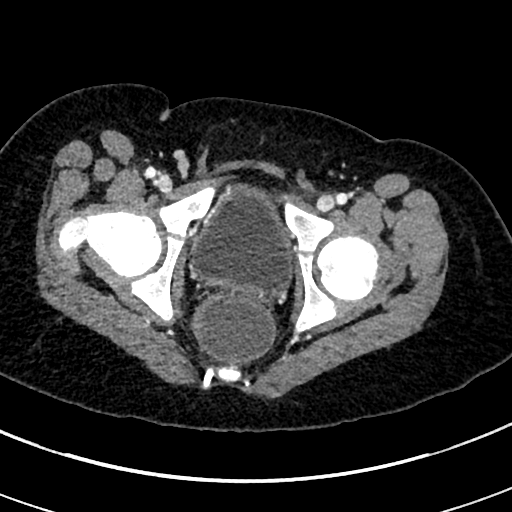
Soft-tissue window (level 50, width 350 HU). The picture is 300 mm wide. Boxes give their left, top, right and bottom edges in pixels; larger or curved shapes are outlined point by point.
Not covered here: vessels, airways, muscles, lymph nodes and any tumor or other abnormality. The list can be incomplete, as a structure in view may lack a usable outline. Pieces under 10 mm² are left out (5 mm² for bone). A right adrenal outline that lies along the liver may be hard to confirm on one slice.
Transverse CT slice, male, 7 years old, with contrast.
Outlined structures:
| Structure | Location |
|---|---|
| Urinary bladder | outline (234, 185) (259, 190) (277, 213) (293, 264) (291, 281) (279, 293) (263, 293) (219, 283) (203, 279) (194, 272) (191, 252) (196, 237) (221, 192) |
| Rectum | outline (219, 293) (254, 298) (271, 313) (276, 328) (275, 339) (271, 347) (258, 359) (240, 365) (229, 365) (209, 356) (196, 344) (191, 333) (194, 311) (203, 300) |
| Right proximal femur | outline (109, 212) (143, 215) (152, 221) (160, 241) (160, 252) (155, 263) (146, 271) (133, 276) (117, 273) (94, 250) (87, 239) (67, 252) (62, 250) (59, 232) (68, 220) |
| Left proximal femur | outline (343, 236) (357, 236) (365, 239) (375, 248) (379, 257) (379, 268) (371, 290) (356, 299) (343, 299) (333, 295) (323, 284) (322, 272) (317, 263) (322, 248) (329, 242) |
| Other bones | outline (171, 237) (180, 240) (182, 245) (175, 260) (169, 283) (171, 316) (168, 319) (165, 319) (156, 313) (132, 291) (132, 284) (136, 280) (143, 278) (148, 274) (155, 273) (163, 265) (168, 249) (168, 239); outline (205, 188) (211, 188) (213, 191) (209, 206) (205, 214) (201, 217) (192, 219) (188, 223) (184, 235) (181, 236) (179, 234) (170, 232) (160, 216) (160, 211) (163, 208) (195, 194); left=204, top=370, right=213, bottom=385; left=219, top=369, right=238, bottom=379; outline (288, 204) (326, 220) (332, 224) (331, 231) (317, 243) (312, 251) (305, 251) (299, 248) (298, 238) (289, 228) (286, 222) (286, 206); outline (300, 256) (311, 256) (312, 279) (318, 289) (332, 301) (335, 310) (335, 314) (332, 318) (302, 330) (299, 330) (296, 326) (304, 305) (306, 295) (304, 278) (299, 259) |
| Outer skin contour | outline (110, 83) (151, 86) (176, 102) (230, 97) (304, 108) (327, 114) (374, 136) (416, 140) (452, 157) (477, 180) (510, 227) (510, 360) (459, 391) (431, 399) (403, 413) (362, 419) (328, 429) (262, 435) (199, 433) (135, 419) (103, 417) (1, 380) (1, 144) (29, 117) (56, 98) (80, 88) |